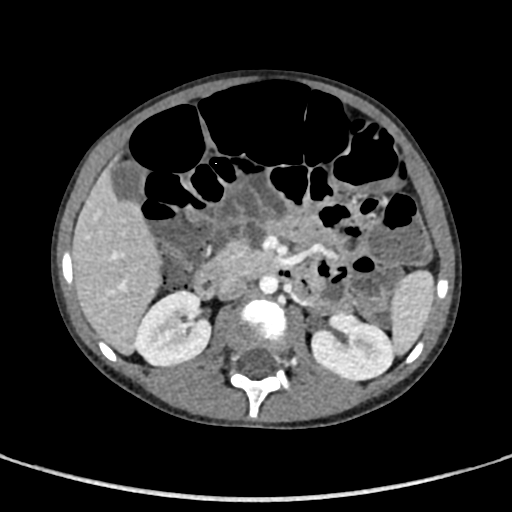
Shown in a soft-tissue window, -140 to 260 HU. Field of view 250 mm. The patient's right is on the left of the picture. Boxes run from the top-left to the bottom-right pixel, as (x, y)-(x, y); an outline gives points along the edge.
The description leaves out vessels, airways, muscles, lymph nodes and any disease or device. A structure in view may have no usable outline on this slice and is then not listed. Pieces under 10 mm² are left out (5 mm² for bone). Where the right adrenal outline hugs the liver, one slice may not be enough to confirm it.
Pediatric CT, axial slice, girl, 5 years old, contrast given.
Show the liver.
Outline (119, 152) (108, 172) (111, 195) (118, 204) (137, 205) (159, 264) (158, 287) (137, 325) (133, 350) (129, 355) (105, 340) (84, 315) (76, 292) (72, 253) (74, 232) (82, 208) (96, 181); about 25.0 cm² on this slice.
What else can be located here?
- Gallbladder: (110, 163)-(142, 201); about 2.6 cm² on this slice
- Large intestine: outline (265, 78) (297, 80) (331, 92) (342, 100) (351, 116) (382, 124) (395, 138) (397, 151) (405, 160) (407, 180) (398, 189) (389, 191) (344, 190) (335, 186) (327, 165) (267, 167) (257, 164) (251, 172) (239, 175) (227, 187) (222, 202) (217, 205) (215, 229) (191, 284) (184, 289) (166, 289) (161, 281) (158, 252) (140, 209) (145, 171) (130, 155) (128, 135) (140, 121) (164, 108) (194, 102) (233, 84); outline (360, 254) (369, 256) (381, 265) (397, 265) (404, 271) (404, 275) (395, 288) (391, 299) (390, 326) (388, 328) (367, 320) (356, 307) (354, 292) (350, 285) (350, 267) (353, 260); about 72.9 cm² on this slice
- Right kidney: outline (179, 291) (192, 293) (199, 298) (195, 311) (179, 317) (184, 333) (187, 335) (202, 318) (210, 324) (209, 337) (204, 348) (196, 356) (172, 365) (155, 365) (146, 360) (135, 347) (138, 328) (145, 315) (158, 301); about 9.2 cm² on this slice
- Duodenum: (194, 263)-(224, 299); outline (271, 262) (284, 263) (290, 265) (295, 270) (296, 273) (294, 279) (290, 282) (284, 282) (277, 275) (271, 272) (260, 277) (255, 277) (253, 275) (252, 273) (255, 269); about 3.2 cm² on this slice
- Small intestine: outline (298, 165) (327, 168) (332, 184) (356, 204) (368, 197) (385, 199) (397, 192) (410, 195) (418, 206) (429, 239) (432, 252) (429, 262) (424, 265) (383, 263) (368, 253) (358, 253) (348, 267) (353, 309) (320, 315) (307, 312) (297, 303) (294, 282) (299, 262) (317, 255) (338, 258) (329, 245) (317, 242) (306, 247) (285, 237) (270, 235) (256, 248) (235, 239) (214, 252) (212, 238) (217, 227) (217, 212) (228, 189) (257, 166); about 40.9 cm² on this slice
- Pancreas: (215, 240)-(267, 275); about 2.9 cm² on this slice
- Spinal canal: (240, 346)-(272, 377)
- Left kidney: outline (335, 314) (347, 314) (364, 323) (375, 325) (386, 335) (391, 345) (392, 359) (382, 373) (368, 379) (351, 379) (328, 369) (313, 356) (311, 339) (320, 330) (331, 333) (346, 345) (348, 343) (349, 332) (346, 329) (334, 327) (328, 321); about 9.0 cm² on this slice
- Spleen: outline (417, 270) (428, 271) (433, 278) (434, 290) (431, 307) (416, 339) (404, 352) (397, 354) (393, 348) (393, 299) (402, 280) (409, 273); about 6.1 cm² on this slice
- Skeleton: (62, 253)-(72, 282); (99, 342)-(116, 360); outline (280, 370) (283, 372) (287, 382) (287, 387) (280, 384) (277, 389) (269, 391) (259, 403) (255, 417) (252, 417) (250, 415) (250, 399) (246, 391) (241, 387) (235, 386) (231, 382) (231, 377) (237, 373) (245, 376) (252, 381) (260, 381) (271, 376) (274, 377); (242, 299)-(285, 339); (406, 343)-(422, 362); (437, 280)-(447, 297)
- Outer skin contour: outline (233, 72) (316, 77) (370, 96) (388, 109) (415, 140) (439, 179) (451, 208) (461, 254) (461, 290) (455, 321) (445, 345) (430, 367) (404, 393) (369, 413) (343, 423) (306, 429) (261, 429) (205, 425) (166, 413) (124, 390) (92, 364) (72, 338) (56, 302) (51, 278) (54, 223) (66, 187) (87, 150) (115, 123) (162, 94) (194, 80)